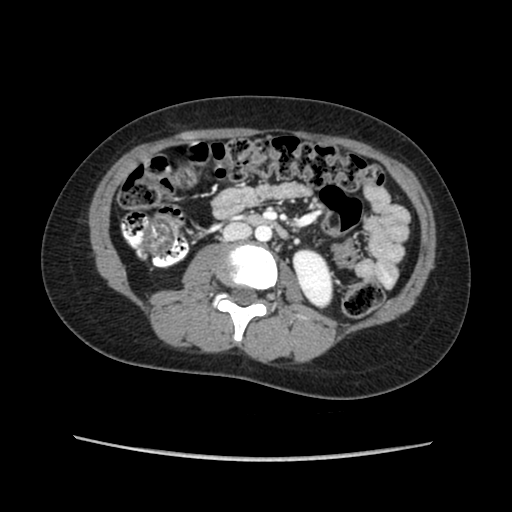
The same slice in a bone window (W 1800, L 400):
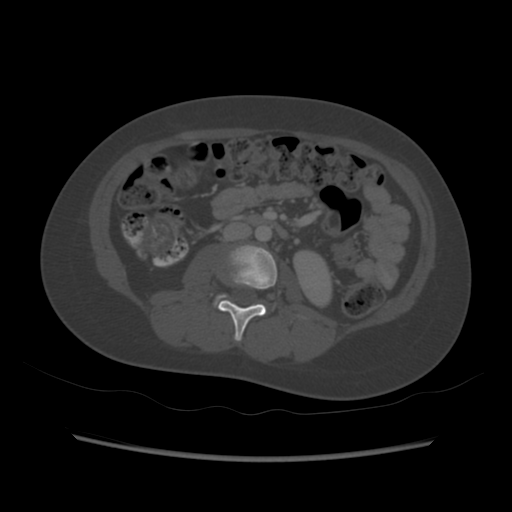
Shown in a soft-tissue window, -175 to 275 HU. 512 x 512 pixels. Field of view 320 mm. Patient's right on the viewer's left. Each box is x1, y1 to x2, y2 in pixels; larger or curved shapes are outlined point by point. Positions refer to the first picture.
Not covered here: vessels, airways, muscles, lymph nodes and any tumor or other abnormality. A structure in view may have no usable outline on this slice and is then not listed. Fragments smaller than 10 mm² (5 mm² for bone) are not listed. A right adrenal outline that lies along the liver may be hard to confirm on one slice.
Transverse CT slice, 10-year-old female, IV and oral contrast given.
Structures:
Duodenum: outline [251, 214, 257, 214, 266, 220, 272, 220, 276, 222, 287, 233, 286, 237, 281, 237, 277, 230, 269, 223, 262, 223, 255, 226, 247, 222, 243, 218, 244, 215]; 1.4 cm². The small intestine is at outline [294, 180, 311, 189, 313, 192, 312, 195, 309, 197, 297, 196, 292, 198, 265, 199, 260, 205, 248, 207, 241, 213, 231, 217, 217, 219, 213, 215, 213, 207, 210, 201, 218, 192, 225, 188, 255, 187, 258, 185, 279, 184]; outline [366, 182, 383, 188, 390, 196, 390, 202, 401, 204, 409, 213, 409, 235, 402, 243, 405, 254, 397, 264, 399, 274, 389, 290, 374, 276, 361, 278, 356, 273, 356, 264, 371, 256, 368, 249, 369, 237, 363, 228, 363, 223, 375, 211, 363, 192]; 21.8 cm². Large intestine: outline [272, 135, 290, 135, 304, 141, 329, 143, 340, 152, 354, 152, 381, 166, 385, 173, 382, 185, 366, 179, 351, 194, 360, 197, 363, 210, 350, 231, 340, 236, 323, 231, 324, 207, 316, 191, 300, 177, 264, 179, 254, 173, 242, 181, 212, 177, 190, 188, 177, 189, 170, 197, 185, 212, 182, 232, 189, 243, 187, 256, 167, 266, 154, 266, 136, 257, 122, 233, 121, 221, 127, 212, 119, 206, 117, 196, 123, 181, 137, 164, 159, 153, 175, 161, 188, 146, 199, 141, 226, 141, 237, 137, 252, 140]; x1=332 y1=237 x2=356 y2=268; x1=342 y1=279 x2=387 y2=318; 69.0 cm². Left kidney at x1=292 y1=249 x2=332 y2=307; 6.5 cm². Bones: outline [221, 294, 225, 294, 226, 296, 223, 298, 224, 299, 227, 299, 240, 307, 247, 307, 256, 303, 261, 303, 266, 307, 266, 312, 262, 316, 256, 315, 248, 321, 241, 335, 241, 339, 239, 341, 234, 339, 235, 329, 230, 314, 227, 311, 221, 311, 214, 305, 216, 297]; x1=229 y1=246 x2=277 y2=289. The skin surface is at outline [219, 96, 288, 96, 347, 106, 400, 131, 433, 164, 461, 218, 469, 254, 470, 288, 465, 317, 454, 342, 423, 375, 398, 389, 373, 397, 320, 399, 243, 379, 124, 363, 90, 347, 57, 314, 42, 278, 41, 246, 52, 208, 72, 174, 100, 144, 131, 121, 181, 102].